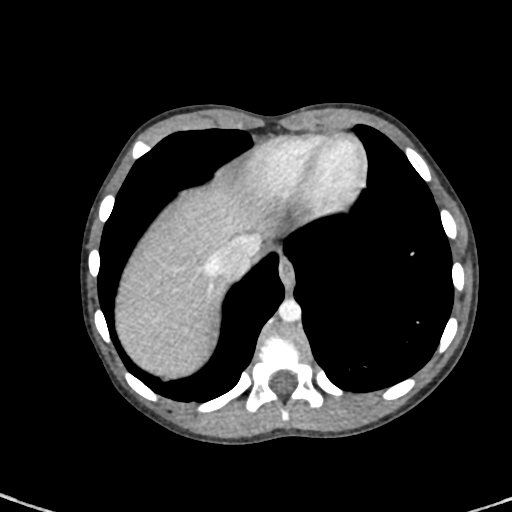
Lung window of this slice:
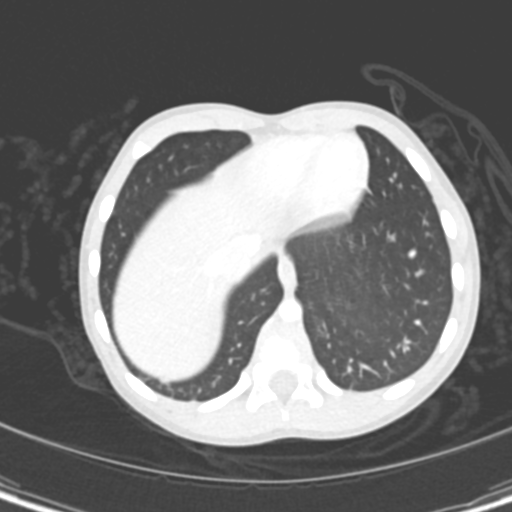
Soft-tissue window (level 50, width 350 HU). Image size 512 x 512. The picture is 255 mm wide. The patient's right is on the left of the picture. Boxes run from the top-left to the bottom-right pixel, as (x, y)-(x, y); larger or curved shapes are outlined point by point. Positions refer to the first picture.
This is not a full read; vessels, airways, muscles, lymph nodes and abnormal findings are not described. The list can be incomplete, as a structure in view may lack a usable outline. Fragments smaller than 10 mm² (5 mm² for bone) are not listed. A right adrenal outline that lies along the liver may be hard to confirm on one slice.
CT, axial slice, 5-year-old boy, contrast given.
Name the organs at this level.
Right lung, liver, heart, spinal canal, esophagus and left lung.
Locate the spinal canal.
At (269, 371)-(296, 394).
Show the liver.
Outline (208, 187) (225, 188) (237, 194) (278, 218) (280, 224) (269, 250) (253, 263) (243, 251) (230, 252) (221, 260) (219, 269) (226, 284) (213, 316) (209, 355) (187, 375) (163, 377) (141, 367) (125, 349) (116, 324) (118, 290) (130, 258) (173, 202) (188, 190).
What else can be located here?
Right lung: outline (212, 129) (240, 130) (249, 135) (251, 143) (217, 167) (205, 180) (178, 189) (136, 239) (123, 264) (113, 296) (112, 329) (116, 340) (123, 353) (141, 371) (164, 383) (182, 380) (199, 372) (214, 355) (222, 333) (224, 303) (229, 292) (271, 254) (277, 258) (277, 276) (283, 287) (283, 298) (261, 326) (251, 358) (237, 382) (224, 393) (206, 401) (180, 401) (157, 393) (126, 366) (100, 305) (100, 243) (116, 197) (136, 161) (171, 134)
Heart: outline (338, 132) (354, 135) (367, 160) (365, 185) (346, 209) (309, 219) (285, 219) (249, 201) (237, 191) (234, 184) (236, 171) (245, 156) (260, 143) (288, 135) (318, 133) (333, 136)
Esophagus: (279, 260)-(294, 286)
Left lung: outline (358, 125) (368, 126) (382, 134) (403, 154) (425, 183) (449, 247) (453, 288) (451, 310) (431, 356) (404, 379) (370, 391) (339, 387) (316, 360) (302, 322) (302, 306) (294, 295) (296, 270) (285, 251) (290, 237) (327, 228) (349, 218) (368, 188) (368, 154) (354, 130)
Bones: (88, 250)-(99, 275); (95, 310)-(109, 341); (99, 196)-(113, 221); (126, 374)-(156, 400); (133, 141)-(149, 157); outline (244, 372) (247, 374) (250, 383) (242, 392) (217, 409) (208, 412) (204, 412) (199, 409) (200, 406) (206, 402) (213, 400) (230, 391) (238, 383); outline (276, 337) (293, 347) (297, 353) (297, 362) (299, 364) (305, 364) (311, 369) (311, 385) (322, 398) (319, 406) (313, 407) (307, 399) (293, 398) (292, 394) (298, 386) (298, 375) (291, 369) (280, 368) (272, 372) (267, 381) (268, 387) (276, 396) (275, 399) (262, 403) (254, 411) (250, 411) (246, 407) (254, 387) (253, 369) (256, 364) (262, 361) (260, 354) (262, 353) (262, 348) (267, 344) (266, 342); (282, 411)-(287, 419); (317, 371)-(341, 395); (384, 380)-(414, 399); (406, 149)-(430, 180); (440, 318)-(457, 351); (441, 210)-(456, 237); (452, 263)-(464, 289)
Skin surface: outline (333, 102) (368, 106) (399, 121) (421, 143) (461, 202) (471, 225) (478, 261) (477, 305) (467, 343) (453, 368) (424, 399) (395, 419) (362, 433) (343, 437) (282, 437) (246, 444) (211, 443) (175, 433) (140, 412) (119, 392) (89, 335) (82, 301) (81, 257) (94, 201) (131, 136) (147, 121) (164, 112) (213, 104) (260, 114) (278, 114)